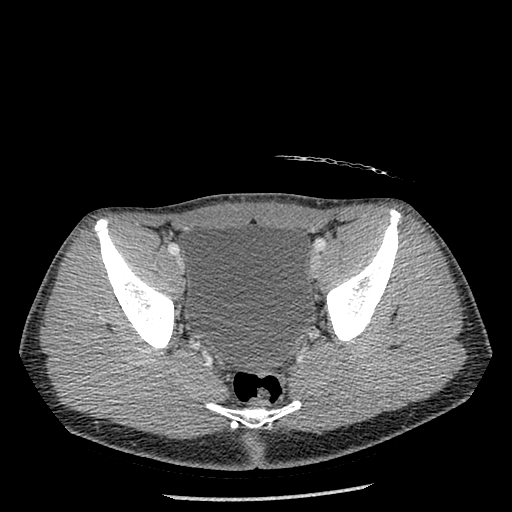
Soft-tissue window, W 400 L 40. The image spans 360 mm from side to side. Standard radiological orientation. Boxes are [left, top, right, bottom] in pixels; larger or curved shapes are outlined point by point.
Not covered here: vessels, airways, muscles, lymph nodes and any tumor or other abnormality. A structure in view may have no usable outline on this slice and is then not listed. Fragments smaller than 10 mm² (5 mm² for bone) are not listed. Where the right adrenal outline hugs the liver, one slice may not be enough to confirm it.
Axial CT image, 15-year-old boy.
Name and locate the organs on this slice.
Urinary bladder: outline 247,224 292,228 308,236 311,245 308,273 316,317 300,333 295,353 284,363 266,368 234,369 219,360 186,326 188,278 175,240 183,232. Rectum: outline 240,371 272,372 277,374 282,379 285,387 283,399 277,405 267,407 240,404 233,396 230,388 232,375 235,372. Bones: outline 100,220 106,221 107,233 112,243 134,274 172,302 173,327 164,347 154,347 144,340 122,309 102,260 100,241 95,229; outline 295,401 299,402 300,404 297,409 271,421 266,421 255,427 248,427 243,422 233,419 217,411 214,411 208,407 208,404 214,404 230,410 255,410 258,408 264,408 267,411 269,411 279,410 290,405; outline 393,210 399,217 396,224 397,251 389,278 363,330 350,340 342,340 334,331 326,297 332,289 357,275 371,262 391,222 390,213. The skin surface is at outline 246,192 278,192 334,199 393,198 415,209 454,256 469,285 489,339 489,358 467,398 439,417 368,449 324,463 272,471 233,473 169,465 104,447 68,429 39,391 20,352 28,312 48,267 68,235 86,215 101,208 151,208 216,194.